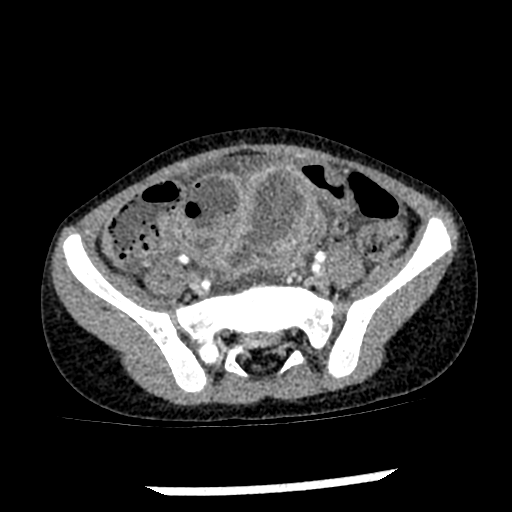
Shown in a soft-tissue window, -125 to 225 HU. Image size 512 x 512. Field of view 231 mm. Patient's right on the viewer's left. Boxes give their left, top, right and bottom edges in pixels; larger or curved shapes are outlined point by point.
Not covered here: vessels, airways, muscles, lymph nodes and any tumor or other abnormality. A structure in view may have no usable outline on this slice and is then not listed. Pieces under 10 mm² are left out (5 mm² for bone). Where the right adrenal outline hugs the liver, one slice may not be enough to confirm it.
Axial CT image, 4 y, male, contrast-enhanced.
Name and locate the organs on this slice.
Large intestine at outline (165, 178) (177, 178) (185, 187) (172, 227) (173, 246) (152, 260) (141, 272) (129, 273) (113, 264) (103, 252) (100, 245) (101, 229) (122, 200) (141, 187); outline (286, 158) (326, 162) (346, 177) (352, 170) (358, 170) (391, 191) (407, 210) (407, 237) (400, 253) (387, 262) (376, 262) (360, 253) (356, 240) (365, 223) (347, 188) (345, 209) (333, 210) (326, 215) (321, 243) (295, 270) (284, 275) (257, 272) (230, 282) (222, 279) (220, 254) (240, 213) (249, 180) (267, 164). Small intestine at outline (211, 172) (237, 175) (243, 185) (241, 204) (219, 250) (215, 272) (174, 247) (174, 225) (188, 183). Bones at outline (72, 234) (79, 235) (84, 251) (93, 266) (117, 291) (146, 310) (166, 313) (169, 316) (176, 335) (203, 370) (206, 379) (201, 389) (186, 391) (182, 388) (153, 338) (132, 317) (95, 294) (74, 275) (63, 249) (63, 243); outline (280, 286) (309, 292) (333, 305) (331, 329) (320, 347) (313, 346) (306, 332) (297, 325) (269, 332) (244, 332) (223, 327) (212, 335) (218, 355) (214, 361) (206, 362) (200, 354) (205, 342) (194, 338) (177, 319) (178, 309) (209, 298) (232, 296) (252, 288); left=225, top=346, right=246, bottom=376; left=281, top=351, right=303, bottom=371; outline (432, 218) (442, 222) (449, 236) (450, 248) (387, 296) (375, 309) (363, 334) (354, 368) (348, 374) (336, 377) (328, 368) (330, 354) (344, 327) (351, 305) (381, 289) (405, 267) (418, 248). Skin surface: outline (251, 127) (292, 128) (334, 140) (420, 180) (451, 203) (469, 235) (477, 270) (475, 315) (461, 351) (438, 377) (415, 391) (332, 413) (262, 420) (178, 422) (125, 417) (99, 407) (76, 391) (62, 376) (44, 338) (41, 282) (55, 232) (77, 208) (157, 154) (192, 138).